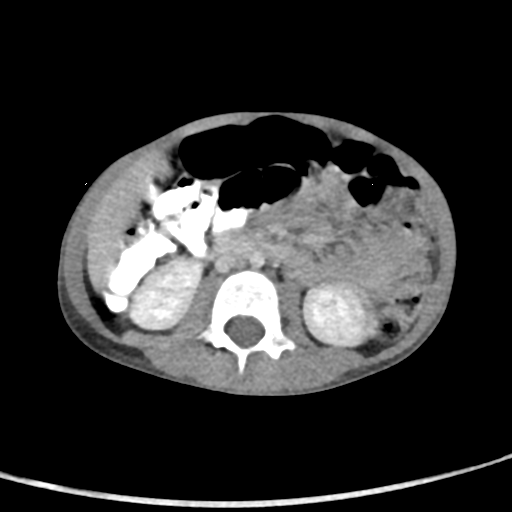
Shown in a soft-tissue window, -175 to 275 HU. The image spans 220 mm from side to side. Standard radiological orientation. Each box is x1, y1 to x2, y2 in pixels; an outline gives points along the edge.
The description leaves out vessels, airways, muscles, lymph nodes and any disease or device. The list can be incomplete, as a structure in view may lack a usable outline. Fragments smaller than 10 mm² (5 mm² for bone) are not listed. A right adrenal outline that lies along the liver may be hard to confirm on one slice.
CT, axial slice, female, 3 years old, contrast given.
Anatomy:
Liver: outline [156, 151, 160, 151, 162, 155, 153, 166, 139, 205, 119, 235, 102, 286, 97, 290, 90, 279, 87, 263, 88, 238, 94, 214, 112, 184, 137, 161]
Gallbladder: x1=155 y1=159 x2=168 y2=175
Duodenum: x1=209 y1=234 x2=294 y2=260
Small bowel: x1=123 y1=224 x2=135 y2=238; outline [169, 159, 174, 160, 186, 175, 204, 183, 226, 180, 245, 170, 267, 166, 290, 168, 304, 180, 331, 170, 342, 180, 347, 195, 368, 224, 396, 230, 412, 239, 426, 254, 409, 256, 401, 263, 395, 287, 383, 301, 375, 301, 360, 284, 346, 277, 335, 277, 309, 286, 301, 284, 288, 266, 296, 250, 283, 240, 288, 230, 281, 224, 269, 225, 263, 236, 220, 233, 212, 239, 207, 257, 195, 257, 184, 246, 184, 230, 175, 220, 164, 217, 156, 221, 151, 216, 142, 217, 138, 213, 152, 175, 162, 177, 170, 171]
Large bowel: outline [149, 217, 156, 223, 165, 219, 174, 221, 181, 228, 184, 240, 174, 252, 167, 252, 161, 256, 137, 283, 130, 295, 127, 309, 124, 312, 112, 312, 103, 298, 106, 278, 120, 243, 123, 240, 131, 240, 138, 224]; outline [270, 113, 300, 118, 322, 127, 336, 139, 345, 136, 358, 138, 389, 153, 422, 184, 436, 237, 435, 246, 425, 249, 394, 227, 370, 223, 350, 197, 344, 180, 332, 169, 325, 169, 306, 179, 287, 165, 271, 164, 243, 169, 223, 179, 203, 181, 187, 174, 179, 166, 177, 144, 185, 134]; outline [415, 256, 426, 258, 431, 267, 429, 285, 425, 297, 406, 331, 395, 341, 384, 342, 377, 336, 378, 312, 394, 292, 398, 284, 402, 264]
Right kidney: outline [177, 258, 192, 258, 202, 263, 202, 274, 187, 309, 181, 318, 167, 329, 154, 330, 139, 326, 132, 320, 129, 313, 134, 293, 155, 269]
Left kidney: outline [335, 279, 349, 280, 357, 284, 368, 295, 373, 306, 376, 319, 375, 330, 360, 343, 349, 346, 326, 343, 315, 337, 304, 321, 303, 303, 307, 293, 314, 286]
Bone: outline [243, 272, 259, 274, 273, 285, 277, 296, 281, 332, 294, 347, 282, 350, 276, 359, 263, 350, 250, 351, 240, 371, 238, 356, 233, 351, 224, 346, 216, 347, 202, 334, 210, 328, 214, 301, 221, 285, 230, 276] with a hole [237, 314, 252, 315, 265, 328, 265, 335, 251, 348, 241, 349, 223, 331, 225, 322]
Body surface (skin): outline [242, 112, 328, 112, 346, 123, 398, 141, 443, 192, 456, 238, 453, 284, 445, 310, 432, 332, 402, 360, 361, 379, 322, 391, 271, 396, 232, 394, 171, 381, 117, 363, 87, 346, 68, 325, 58, 296, 60, 249, 68, 222, 94, 180, 121, 156, 160, 136, 198, 122]